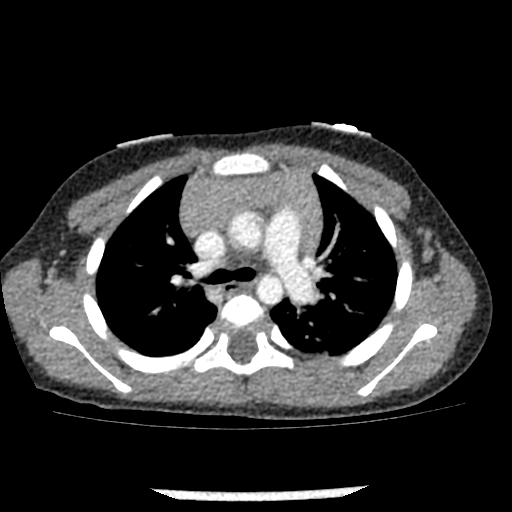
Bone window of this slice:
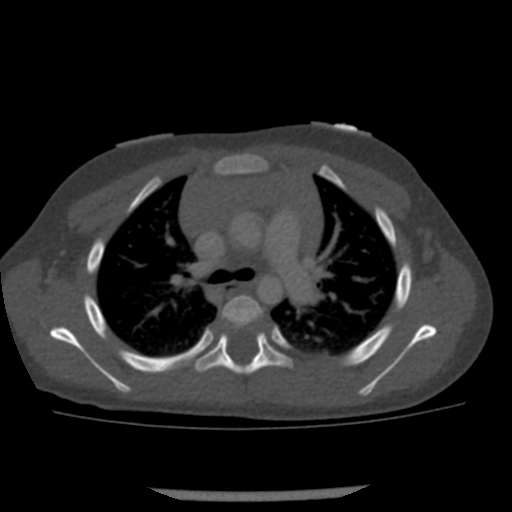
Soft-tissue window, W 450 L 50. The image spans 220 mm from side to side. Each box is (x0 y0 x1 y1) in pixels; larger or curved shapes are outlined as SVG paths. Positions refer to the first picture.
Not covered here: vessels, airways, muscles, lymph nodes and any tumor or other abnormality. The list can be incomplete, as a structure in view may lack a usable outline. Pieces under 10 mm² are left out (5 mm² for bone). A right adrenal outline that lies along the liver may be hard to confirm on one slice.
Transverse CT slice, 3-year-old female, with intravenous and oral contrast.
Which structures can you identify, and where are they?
| Organ or tissue | Where |
|---|---|
| Right lung | outline M180 177L184 181L177 202V225L192 259L175 262V270L165 282L169 286L163 292L184 299L200 290L215 313L197 330V338L191 344L185 339L171 345L166 343L156 352H145L120 337L107 321L98 298V273L108 243L118 229L149 197Z with a hole M167 221L178 244L175 248L166 246L163 241Z with a hole M171 296L178 302L175 312L168 304L157 320L151 317L141 328L134 332L131 330L149 309Z |
| Thymus | outline M295 168H303L310 175L321 208V234L313 254L302 255L304 225L297 209L288 203L245 209L232 216L222 228L207 229L193 236L184 230L179 208L183 190L190 178L196 175L249 177Z |
| Esophagus | (220 282 255 295) |
| Left lung | outline M284 301H286L291 308L285 310V315L288 316L293 313L296 322H299L304 315L313 314L310 319L305 320V325L308 327L307 330L303 332L289 331L288 328L292 323L290 321L285 325V327H282L272 317V311Z; outline M317 177L332 184L369 215L389 247L395 269L393 293L379 320L360 339L354 338L342 344L332 340L336 335L326 327L319 328L325 333L321 334L316 324L321 314L315 309L322 302L335 303L339 300L335 291L323 289V282L334 278L336 274L332 266L349 246L346 243L335 252L344 229L336 211L331 213L334 222L331 236L325 244L322 241L326 217L315 181Z with a hole M352 275L376 278L361 284L353 282Z with a hole M340 299L354 309H368L364 315L366 320L364 322L357 314H348L339 303Z |
| Bones | outline M55 326H64L72 332L89 355L114 377L129 386L130 390L127 392L120 391L75 346L60 340H56L51 337L49 331Z; outline M85 294H88L94 300L101 312L106 326V337L104 339L95 332L88 320L83 305V297Z; (86 238 104 273); outline M207 328L210 329L213 334V339L211 342L187 364L181 365L166 372L153 373L134 369L125 362L118 353L120 349H124L150 358L175 356L182 354L192 348L200 340Z; outline M156 176L159 177L161 182L130 211H127L130 203L139 191L152 178Z; outline M260 332L265 334L267 342L275 350L291 359L293 364L292 367L265 366L249 374L236 373L222 366L212 367L201 372L194 368L195 361L216 345L222 333L226 334L228 337L226 351L233 361L240 365L248 364L258 351L256 336Z; (214 154 267 174); (221 294 263 327); (271 326 290 348); (318 164 345 189); outline M387 324L392 325L390 334L381 347L373 355L361 363L355 365H344L342 363V360L353 349Z; outline M424 323L433 325L437 330L436 334L433 337H428L414 344L404 354L401 359L378 380L373 389L367 395L359 394L358 391L362 387L369 383L399 355L408 344L416 330Z; (374 206 396 246); (395 262 412 309) |
| Skin surface | outline M307 123L351 126L396 151L416 171L470 246L489 287L491 318L479 352L460 376L429 399L404 409L299 421L104 409L60 397L35 381L1 305V254L25 232L57 189L75 171L122 143L147 136L238 133Z |